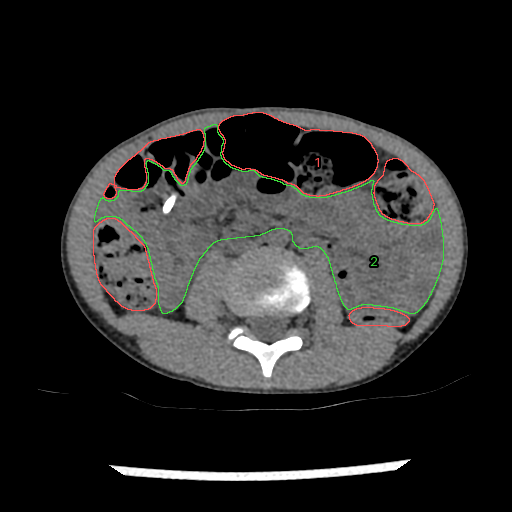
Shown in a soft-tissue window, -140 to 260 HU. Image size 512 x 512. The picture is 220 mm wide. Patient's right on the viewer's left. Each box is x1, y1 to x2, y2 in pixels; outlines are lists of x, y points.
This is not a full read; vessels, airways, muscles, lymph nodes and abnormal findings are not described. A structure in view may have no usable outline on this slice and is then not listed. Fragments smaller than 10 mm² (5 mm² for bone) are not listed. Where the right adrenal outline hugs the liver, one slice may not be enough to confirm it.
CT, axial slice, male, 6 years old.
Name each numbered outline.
1: large intestine
2: small intestine
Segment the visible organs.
| Structure | Location |
|---|---|
| Small intestine | outline [212, 124, 217, 125, 223, 139, 220, 154, 227, 164, 242, 171, 254, 170, 260, 176, 291, 185, 306, 196, 326, 197, 373, 180, 373, 203, 378, 213, 388, 220, 420, 225, 437, 208, 443, 236, 443, 260, 424, 305, 415, 313, 371, 304, 347, 309, 340, 299, 324, 252, 317, 246, 299, 248, 288, 230, 276, 228, 260, 235, 214, 242, 199, 259, 182, 302, 172, 311, 162, 313, 146, 244, 118, 217, 105, 216, 95, 222, 95, 211, 102, 197, 109, 201, 118, 195, 119, 190, 142, 190, 148, 182, 147, 160, 169, 170, 181, 185, 185, 184, 190, 169, 205, 147, 204, 128] |
| Large intestine | outline [106, 218, 120, 221, 145, 247, 156, 288, 155, 303, 148, 309, 131, 310, 121, 306, 98, 280, 93, 255, 93, 229]; outline [196, 129, 200, 129, 203, 133, 203, 146, 190, 165, 183, 183, 177, 179, 171, 169, 164, 168, 155, 161, 146, 158, 144, 160, 146, 182, 142, 188, 116, 187, 114, 197, 104, 197, 103, 193, 109, 183, 114, 183, 114, 176, 118, 169, 148, 142]; outline [252, 112, 269, 114, 305, 130, 360, 134, 374, 148, 377, 167, 368, 179, 357, 185, 316, 196, 254, 169, 231, 165, 222, 154, 225, 140, 218, 125, 230, 116]; outline [361, 307, 373, 307, 394, 310, 406, 315, 409, 318, 409, 321, 405, 325, 401, 326, 356, 325, 350, 321, 348, 315, 352, 310]; outline [392, 158, 402, 160, 424, 180, 429, 190, 434, 205, 427, 219, 421, 223, 407, 223, 391, 219, 382, 214, 378, 208, 373, 193, 374, 185, 383, 174, 386, 161] |
| Bones | outline [236, 328, 240, 328, 242, 330, 238, 334, 239, 336, 242, 335, 267, 345, 271, 345, 277, 341, 291, 336, 299, 337, 302, 341, 302, 344, 297, 350, 288, 350, 281, 354, 275, 361, 271, 374, 267, 377, 263, 374, 259, 360, 251, 352, 237, 348, 233, 344, 236, 339, 234, 337, 231, 339, 229, 338, 230, 333]; outline [293, 268, 300, 271, 304, 275, 308, 291, 307, 295, 309, 297, 308, 303, 299, 311, 293, 308, 299, 302, 299, 300, 294, 295, 286, 298, 281, 305, 278, 301, 275, 303, 269, 303, 264, 298, 265, 296, 273, 295, 276, 291, 280, 293, 283, 292, 282, 289, 288, 283, 286, 279, 287, 273] |
| Skin surface | outline [205, 108, 296, 108, 333, 114, 406, 140, 428, 156, 445, 175, 465, 220, 465, 272, 457, 296, 439, 326, 390, 371, 357, 387, 333, 393, 254, 395, 218, 391, 149, 369, 121, 351, 86, 318, 72, 296, 60, 253, 64, 220, 78, 187, 117, 146, 159, 124] |